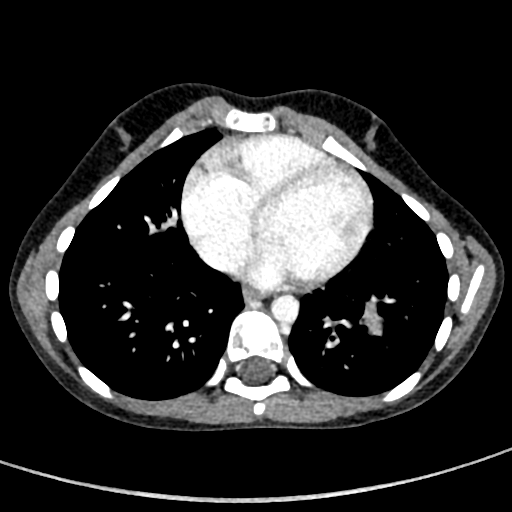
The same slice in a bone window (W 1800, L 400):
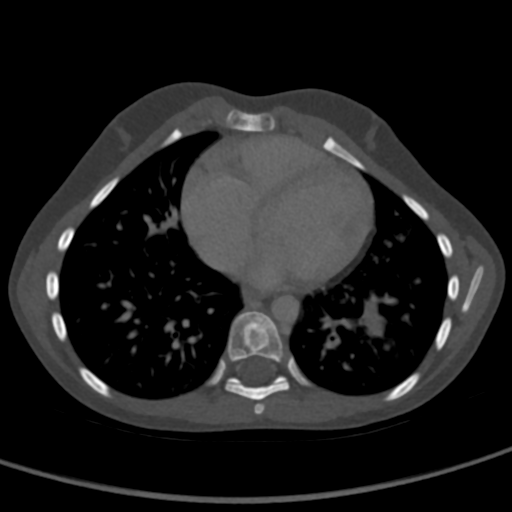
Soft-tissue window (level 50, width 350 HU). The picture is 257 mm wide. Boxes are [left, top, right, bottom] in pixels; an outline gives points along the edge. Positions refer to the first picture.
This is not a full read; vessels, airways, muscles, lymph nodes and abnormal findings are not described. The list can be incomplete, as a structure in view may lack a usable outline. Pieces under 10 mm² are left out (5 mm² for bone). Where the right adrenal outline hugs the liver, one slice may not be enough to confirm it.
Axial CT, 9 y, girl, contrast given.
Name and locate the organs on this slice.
[{"structure": "vertebral canal", "location": ["[239, 356, 273, 384]"]},
{"structure": "right lung", "location": ["outline 201,132 215,132 217,136 199,152 185,172 178,205 170,203 158,222 148,213 141,215 147,226 145,238 181,227 195,256 236,285 242,307 231,318 225,346 213,370 200,385 156,399 129,395 101,379 76,352 60,307 62,263 79,226 121,180 152,155 with a hole 110,272 114,275 112,286 100,289 96,284 106,281 with a hole 121,299 128,299 136,306 132,317 123,323 114,321 125,310 119,302 with a hole 168,318 176,321 176,331 180,332 182,339 200,332 203,334 194,345 194,358 189,345 184,344 186,360 181,368 179,351 171,349 171,339 163,331 with a hole 131,329 136,329 138,334 129,340 126,335"]},
{"structure": "left lung", "location": ["outline 369,177 400,198 433,235 443,257 447,284 439,326 418,365 392,387 375,393 348,395 310,379 296,361 290,348 290,337 304,315 304,299 320,293 325,295 340,284 370,247 376,234 376,203 with a hole 371,289 378,295 386,291 398,299 394,306 379,307 388,320 384,337 373,338 370,345 362,330 354,332 340,327 338,332 342,343 320,360 319,351 327,333 319,328 323,312 334,318 357,317 363,310 363,299 with a hole 344,291 356,299 353,304 349,300 344,304 339,302"]},
{"structure": "heart", "location": ["outline 240,133 295,136 350,167 367,186 372,202 367,233 346,264 323,282 300,291 260,289 207,264 192,246 181,211 187,176 198,159 219,140"]},
{"structure": "esophagus", "location": ["[242, 285, 270, 302]"]},
{"structure": "right nipple area", "location": ["outline 115,118 121,121 128,128 132,137 132,144 125,153 121,152 120,137 110,123"]},
{"structure": "left nipple area", "location": ["outline 373,114 377,116 381,120 381,122 377,138 376,153 372,156 363,150 356,142 358,137 368,125 370,118"]},
{"structure": "bone", "location": ["[45, 271, 58, 299]", "[51, 312, 66, 341]", "[57, 227, 74, 251]", "outline 81,367 88,370 107,386 110,397 106,397 98,393 83,380 79,372 79,369", "outline 116,176 118,177 118,180 107,195 98,204 91,208 89,207 90,201 98,190", "[162, 128, 182, 145]", "[209, 359, 225, 384]", "outline 278,376 283,376 287,380 289,388 286,390 274,392 261,400 252,400 228,391 225,388 227,380 232,377 238,379 245,386 258,387 269,385", "[226, 110, 275, 132]", "[227, 312, 283, 361]", "[254, 403, 264, 414]", "[287, 357, 309, 385]", "outline 330,136 355,157 364,166 365,169 361,169 352,165 344,159 324,149 322,145", "outline 415,373 419,374 419,378 414,386 407,393 393,400 387,401 384,399 394,388", "[402, 194, 429, 220]", "[435, 317, 451, 349]", "[437, 233, 453, 257]", "[448, 275, 459, 300]", "outline 481,265 483,267 483,274 481,280 474,294 469,309 466,312 463,312 461,310 461,307 468,292 471,279 476,269"]},
{"structure": "body surface (skin)", "location": ["outline 184,83 210,84 255,96 293,90 324,90 349,98 376,114 426,172 481,224 501,257 503,289 472,356 439,392 399,415 355,427 181,431 143,427 100,413 68,392 46,369 22,332 10,302 10,275 20,244 41,209 119,113 156,90"]}]